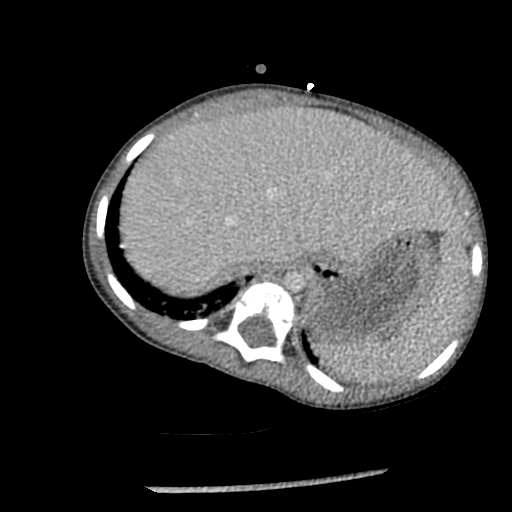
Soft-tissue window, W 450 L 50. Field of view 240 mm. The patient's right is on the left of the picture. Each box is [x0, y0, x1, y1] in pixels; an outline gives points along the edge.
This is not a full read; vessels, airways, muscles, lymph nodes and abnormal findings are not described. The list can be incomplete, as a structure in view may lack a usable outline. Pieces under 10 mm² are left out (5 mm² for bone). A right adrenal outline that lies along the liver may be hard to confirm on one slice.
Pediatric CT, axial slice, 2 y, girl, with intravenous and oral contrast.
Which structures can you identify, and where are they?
| Label | Position |
|---|---|
| Spinal canal | [238, 314, 276, 347] |
| Right lung | outline 122,179 125,180 120,222 122,247 132,265 146,279 174,294 199,294 233,282 238,288 237,293 224,308 207,317 174,321 143,309 118,281 106,258 103,237 109,199 |
| Liver | outline 277,107 332,110 382,132 415,155 436,176 454,201 458,218 443,228 416,227 391,233 360,260 330,249 312,247 283,261 240,263 184,294 167,291 139,274 124,250 121,212 130,175 146,152 159,139 178,129 |
| Spleen | outline 451,231 460,231 463,235 469,262 470,292 463,317 448,343 418,368 380,385 345,381 324,370 312,354 310,344 375,344 401,334 417,320 442,283 441,239 |
| Bones | [96, 197, 107, 236]; [108, 275, 134, 308]; [127, 134, 152, 160]; [180, 319, 206, 330]; outline 266,281 281,287 291,298 293,304 292,324 284,338 279,341 273,324 268,317 268,307 266,305 259,313 248,316 239,322 236,330 250,348 264,346 272,349 279,347 283,359 278,361 258,358 248,361 235,346 217,339 215,336 226,332 230,328 235,312 235,304 241,301 241,295 254,284 262,284; [308, 366, 341, 391]; outline 454,341 456,343 456,346 447,360 434,372 425,377 420,377 419,375 428,365; [471, 246, 481, 274] |
| Skin surface | outline 253,80 322,92 388,114 443,147 471,182 481,208 487,240 485,294 477,323 463,352 447,374 427,389 396,403 373,408 321,409 305,405 267,387 179,357 146,342 118,319 92,285 83,256 84,224 96,186 117,153 140,129 178,104 213,89 |